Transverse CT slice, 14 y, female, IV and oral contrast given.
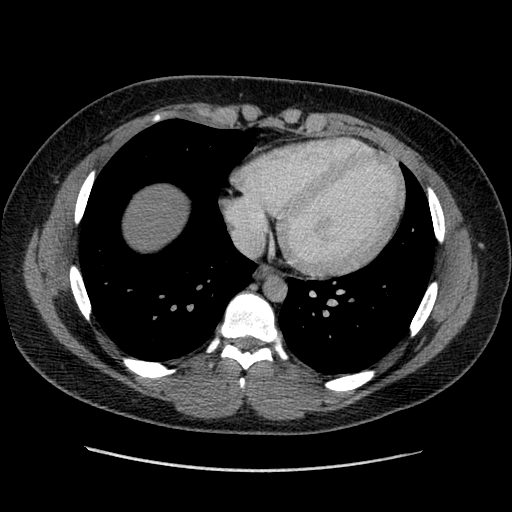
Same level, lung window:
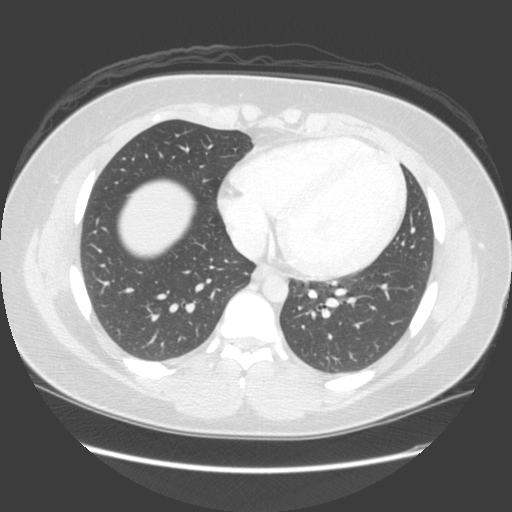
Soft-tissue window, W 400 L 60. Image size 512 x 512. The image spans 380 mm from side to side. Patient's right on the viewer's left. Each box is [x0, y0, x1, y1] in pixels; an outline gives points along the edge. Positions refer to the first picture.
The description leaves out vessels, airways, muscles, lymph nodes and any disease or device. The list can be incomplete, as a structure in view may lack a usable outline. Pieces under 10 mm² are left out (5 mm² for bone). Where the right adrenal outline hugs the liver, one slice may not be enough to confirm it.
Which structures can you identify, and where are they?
[{"structure": "right lung", "location": ["outline 176,119 217,130 239,130 251,139 253,146 229,170 219,187 217,209 233,247 255,268 249,282 229,299 213,330 201,344 177,357 153,361 126,352 98,320 82,273 80,235 92,187 112,157 143,130 165,120 with a hole 159,179 183,187 194,200 194,212 184,233 163,252 154,256 137,256 121,241 117,225 119,215 132,192 144,183 with a hole 199,283 204,286 197,292 195,287 with a hole 160,293 166,295 162,300 157,298 with a hole 192,302 194,309 189,312 185,305 with a hole 173,303 178,308 171,312 169,307"]},
{"structure": "liver", "location": ["outline 155,182 170,182 186,192 191,201 191,211 184,227 169,245 155,252 139,254 123,239 119,221 133,194 141,187"]},
{"structure": "heart", "location": ["outline 312,135 357,136 383,148 397,160 405,190 400,217 378,252 356,269 321,279 287,275 271,264 259,264 248,258 231,239 218,206 222,184 242,161 269,144"]},
{"structure": "spinal canal", "location": ["outline 247,336 257,339 258,343 254,348 244,349 238,345 238,340"]},
{"structure": "esophagus", "location": ["outline 262,266 271,267 274,271 265,277 254,278 252,276 253,272"]},
{"structure": "left lung", "location": ["outline 403,168 421,187 431,217 433,260 425,290 405,332 376,361 357,371 328,373 315,369 288,346 280,327 280,311 288,295 288,282 292,278 335,286 339,278 373,262 394,237 404,217 406,180 with a hole 338,287 346,290 342,296 334,293 with a hole 310,289 317,293 315,298 307,294 with a hole 329,297 335,297 339,302 334,308 325,305 with a hole 349,297 356,299 352,305 347,301 with a hole 325,308 330,311 327,318 321,315"]},
{"structure": "bones", "location": ["outline 73,267 78,271 81,277 85,292 89,300 90,308 87,318 82,313 72,291 70,283 70,270", "outline 92,172 93,181 89,190 89,194 85,203 83,213 77,222 75,220 75,208 78,195 82,185", "outline 127,359 158,363 165,369 173,371 171,373 159,377 144,377 136,373 126,365 125,360", "[155, 115, 159, 119]", "[208, 340, 218, 351]", "outline 243,294 257,296 270,307 273,315 273,326 276,331 276,336 271,341 265,341 247,334 244,336 226,337 222,333 221,329 225,321 228,306 237,296", "outline 228,345 235,347 243,354 246,352 253,354 262,348 267,348 271,353 271,359 262,359 255,361 247,368 244,368 237,360 227,356 222,356 222,351", "[240, 378, 244, 386]", "[276, 341, 286, 358]", "outline 362,372 371,372 372,375 367,381 353,389 337,391 330,389 326,386 328,382 338,378", "outline 433,283 436,285 437,290 432,308 421,327 414,334 412,334 412,329 410,326 412,320 427,290", "outline 429,189 434,193 437,198 443,213 444,234 441,240 436,236 434,230 429,202"]},
{"structure": "skin surface", "location": ["outline 189,74 259,76 360,88 422,110 461,140 495,190 510,227 511,241 510,287 497,325 482,353 462,376 417,405 360,425 309,435 232,435 173,429 105,411 58,389 26,361 16,344 1,293 1,218 16,181 45,140 84,106 135,82"]}]